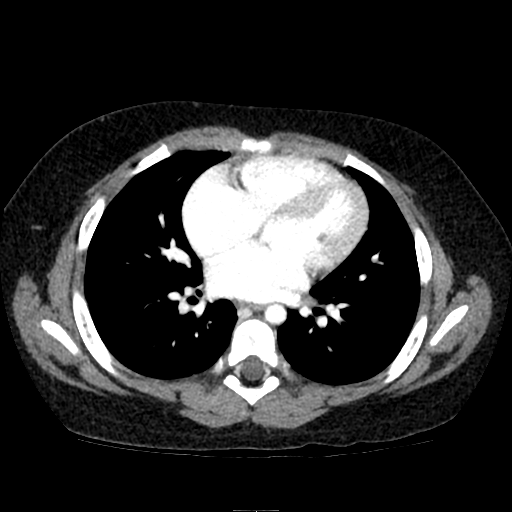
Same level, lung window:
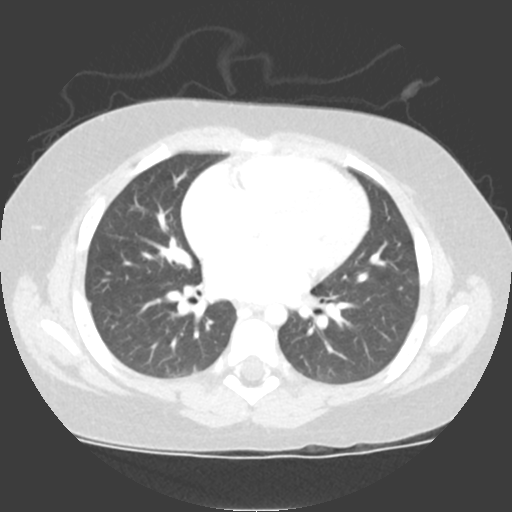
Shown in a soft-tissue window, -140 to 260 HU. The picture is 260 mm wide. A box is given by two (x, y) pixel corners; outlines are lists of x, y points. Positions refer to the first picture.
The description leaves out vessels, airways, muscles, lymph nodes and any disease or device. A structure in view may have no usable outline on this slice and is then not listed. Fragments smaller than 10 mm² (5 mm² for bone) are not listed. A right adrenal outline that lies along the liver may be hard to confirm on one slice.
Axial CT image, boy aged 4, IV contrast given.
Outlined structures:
Right lung: outline (179, 152) (219, 152) (225, 156) (205, 168) (191, 182) (179, 210) (183, 234) (201, 266) (201, 281) (195, 285) (184, 285) (181, 291) (173, 289) (165, 298) (177, 304) (175, 316) (192, 313) (197, 322) (209, 304) (227, 300) (235, 309) (235, 322) (225, 348) (208, 367) (199, 371) (194, 368) (188, 375) (180, 377) (154, 377) (125, 365) (108, 348) (96, 328) (86, 297) (84, 277) (92, 237) (110, 203) (141, 172) with a hole (160, 208) (165, 213) (168, 227) (165, 231) (157, 220) with a hole (172, 235) (192, 258) (189, 270) (181, 264) (170, 264) (154, 245) (166, 246)
Heart: outline (260, 154) (298, 156) (327, 164) (353, 180) (367, 203) (365, 227) (349, 253) (318, 279) (296, 288) (260, 291) (227, 280) (194, 250) (184, 228) (184, 200) (202, 174) (226, 160)
Esophagus: (235, 301)-(257, 309)
Vertebral canal: (243, 358)-(262, 379)
Left lung: outline (352, 171) (360, 172) (378, 184) (391, 197) (403, 217) (413, 239) (419, 298) (404, 341) (381, 370) (358, 381) (326, 383) (307, 377) (292, 366) (280, 348) (278, 330) (288, 319) (289, 312) (293, 311) (304, 319) (311, 319) (312, 325) (307, 330) (309, 335) (316, 328) (323, 330) (331, 319) (339, 326) (350, 323) (341, 314) (342, 310) (352, 306) (350, 303) (333, 301) (335, 295) (321, 301) (311, 290) (345, 261) (370, 227) (368, 196) with a hole (380, 248) (380, 258) (386, 262) (383, 266) (369, 261)
Bone: outline (42, 320) (49, 320) (59, 325) (75, 344) (78, 349) (77, 352) (74, 354) (72, 353) (58, 339) (48, 333) (41, 324); outline (76, 292) (85, 302) (93, 325) (109, 354) (111, 360) (110, 364) (115, 372) (114, 373) (103, 367) (96, 360) (86, 347) (80, 335) (73, 312) (73, 299) (74, 294); outline (100, 198) (103, 200) (104, 203) (101, 215) (87, 246) (82, 249) (79, 249) (79, 234) (83, 219) (92, 206); outline (163, 144) (166, 146) (169, 155) (135, 173) (132, 173) (146, 156) (154, 152); outline (229, 375) (236, 377) (239, 381) (239, 384) (244, 388) (260, 388) (266, 379) (271, 376) (278, 379) (278, 384) (275, 388) (264, 394) (254, 403) (251, 404) (224, 383) (224, 380); (228, 322)-(277, 366); (241, 139)-(270, 153); outline (348, 154) (355, 157) (373, 169) (379, 175) (383, 182) (380, 182) (360, 169) (349, 164) (344, 164) (344, 161); outline (423, 316) (426, 318) (426, 329) (418, 350) (406, 368) (398, 376) (389, 381) (386, 381) (389, 376) (388, 372) (393, 362) (408, 339) (415, 325); (415, 228)-(432, 282); outline (463, 305) (467, 306) (467, 310) (460, 320) (453, 325) (434, 345) (431, 345) (430, 340) (439, 329) (446, 317) (453, 310)
Body surface (skin): outline (164, 100) (310, 108) (374, 116) (419, 132) (453, 159) (510, 234) (511, 271) (510, 300) (489, 358) (469, 395) (449, 419) (422, 433) (380, 443) (270, 451) (185, 451) (131, 447) (90, 439) (70, 429) (59, 418) (22, 358) (1, 300) (1, 213) (33, 166) (67, 133) (109, 112)